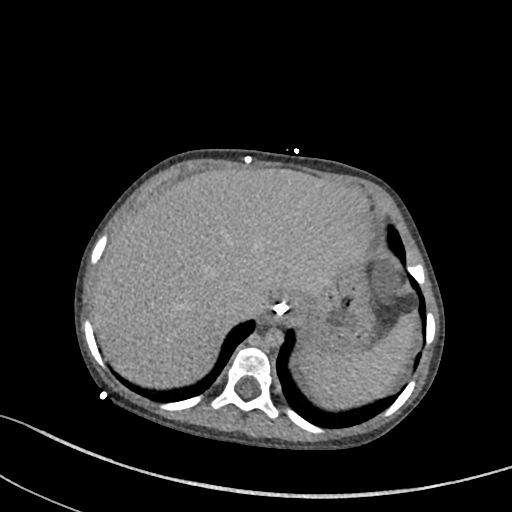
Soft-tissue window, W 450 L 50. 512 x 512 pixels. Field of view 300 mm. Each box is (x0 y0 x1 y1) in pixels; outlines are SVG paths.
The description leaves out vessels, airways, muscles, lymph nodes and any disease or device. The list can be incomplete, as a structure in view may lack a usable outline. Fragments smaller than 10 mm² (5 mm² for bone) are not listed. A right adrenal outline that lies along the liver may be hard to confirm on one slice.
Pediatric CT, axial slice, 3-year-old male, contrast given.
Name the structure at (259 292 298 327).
Esophagus.
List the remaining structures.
- Spinal canal: (235 375 261 399)
- Right lung: (155 393 192 400); outline M247 322L251 323L253 326L249 334L244 337L234 347L229 358L217 374V376L203 390L195 393L205 383L206 379L215 369L221 357L222 348L230 333L241 324H245Z
- Left lung: outline M289 333L293 339V343L285 359V369L301 402L310 410H312L317 416L320 415L332 422H342L349 418H357L372 412L378 407H381L380 410L362 421L339 427H325L317 425L303 417L288 402L282 389V383L276 368L278 355Z; outline M389 228H392L396 232L401 241V245L403 247L404 252L403 260L396 254V252L390 246V242L388 240V235L390 233Z
- Liver: outline M272 167L297 170L365 192L374 213L371 259L337 274L314 295L295 294L282 289L268 292L252 317L239 321L226 332L210 369L193 383L153 389L123 377L104 355L92 311L98 267L116 231L135 211L184 178L209 170Z
- Spleen: outline M405 312L412 316L413 335L405 368L394 388L385 395L358 405L340 409L324 407L304 379L298 358L300 350L306 347L335 355L360 352L382 338Z
- Stomach: outline M359 266L365 268L375 308V326L367 343L349 353L329 352L303 344L297 328L302 297H316L339 276Z
- Large intestine: (372 251 400 305)
- Bones: (85 323 101 362); (92 238 105 261); (165 397 198 409); outline M247 348H255L262 352L269 363L270 382L268 391L271 403L277 411L274 417H271L262 409L256 407L252 409H242L233 403H227L218 407H214L212 404L224 391L228 383L229 371L238 353Z with a hole M245 374L254 376L261 387L260 395L249 402L242 401L233 389L237 380Z; (288 411 318 432); outline M410 383L413 384V388L409 396L396 410L389 414L387 412L390 407Z; (409 265 423 282); (426 315 435 341)
- Skin surface: outline M209 148L259 150L277 155L292 153L301 158L310 156L347 164L383 181L409 212L439 290L444 320L443 347L435 376L423 397L399 422L374 440L341 449H282L209 439L156 423L116 405L107 398L104 390L100 391L90 374L78 344L74 320L76 279L90 238L117 199L149 169L174 155Z